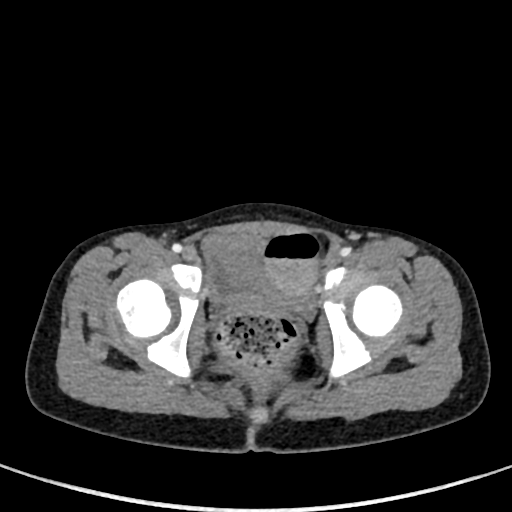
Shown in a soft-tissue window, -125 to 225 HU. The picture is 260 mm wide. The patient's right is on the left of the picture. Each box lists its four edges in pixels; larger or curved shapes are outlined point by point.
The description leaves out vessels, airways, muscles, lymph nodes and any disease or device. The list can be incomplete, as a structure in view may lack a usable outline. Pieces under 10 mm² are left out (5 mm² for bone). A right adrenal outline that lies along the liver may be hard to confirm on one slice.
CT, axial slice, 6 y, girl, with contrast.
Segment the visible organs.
| Organ or tissue | Where |
|---|---|
| Small bowel | outline (292, 231) (309, 232) (320, 243) (316, 277) (312, 289) (307, 295) (293, 295) (282, 290) (269, 279) (262, 267) (262, 252) (268, 240) (277, 234) |
| Bladder | outline (211, 250) (219, 250) (229, 258) (255, 266) (264, 279) (281, 292) (282, 301) (219, 302) (213, 299) (208, 286) (205, 260) (205, 254) |
| Rectum | outline (241, 310) (281, 314) (289, 318) (297, 328) (298, 348) (293, 360) (284, 373) (262, 391) (246, 383) (224, 360) (216, 345) (215, 333) (219, 323) (229, 314) |
| Uterus with cervix | left=228, top=303, right=264, bottom=310 |
| Head of the right femur | left=117, top=280, right=170, bottom=336 |
| Head of the left femur | left=354, top=287, right=400, bottom=335 |
| Remaining bones | outline (183, 297) (195, 300) (197, 307) (189, 328) (185, 346) (185, 356) (189, 371) (186, 375) (181, 376) (151, 360) (148, 356) (148, 348) (164, 336) (170, 334) (179, 325) (182, 314) (180, 299); left=172, top=264, right=201, bottom=291; outline (327, 302) (340, 304) (342, 306) (347, 326) (360, 340) (369, 355) (369, 359) (365, 363) (342, 375) (334, 375) (332, 373) (334, 342) (324, 307); left=326, top=268, right=343, bottom=287 |
| Body surface (skin) | outline (252, 202) (287, 204) (343, 222) (397, 230) (425, 240) (449, 254) (466, 273) (473, 287) (487, 340) (489, 384) (478, 407) (449, 425) (384, 443) (318, 453) (240, 455) (184, 451) (124, 441) (57, 421) (35, 407) (25, 382) (30, 341) (50, 281) (64, 258) (77, 245) (114, 228) (177, 221) (226, 206) |